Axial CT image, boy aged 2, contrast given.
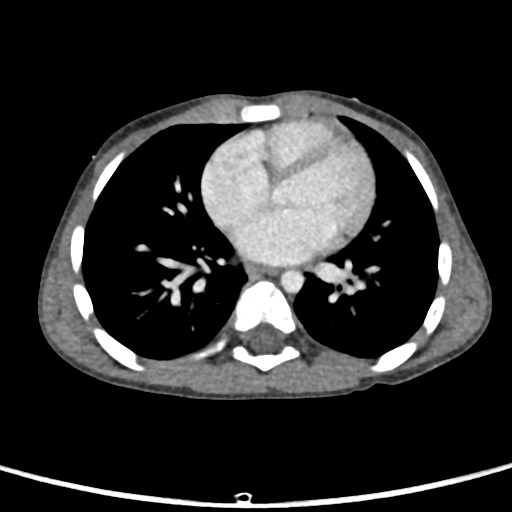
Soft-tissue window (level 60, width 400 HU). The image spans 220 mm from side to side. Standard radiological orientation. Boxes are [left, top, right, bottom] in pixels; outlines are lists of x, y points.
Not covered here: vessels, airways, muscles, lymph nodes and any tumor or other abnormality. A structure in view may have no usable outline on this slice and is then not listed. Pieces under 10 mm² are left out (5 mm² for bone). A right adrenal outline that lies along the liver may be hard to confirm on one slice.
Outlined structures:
Spinal canal: outline 262,324 270,325 275,329 278,334 278,346 274,350 269,352 258,352 253,348 251,343 251,336 253,331 256,327
Right lung: outline 198,124 240,127 213,149 199,177 199,195 205,213 229,244 231,253 213,258 204,253 202,246 192,245 194,251 201,253 193,263 155,254 155,262 176,271 172,277 159,281 162,289 159,299 167,297 171,306 178,308 182,304 180,287 194,276 191,293 194,296 203,293 214,271 212,262 220,267 241,268 246,278 239,287 228,317 206,343 174,357 148,357 115,338 98,318 82,267 84,237 98,198 127,158 168,128 with a hole 178,200 188,208 185,217 181,214 170,216 162,210 164,205 173,207 with a hole 137,243 145,243 153,252 135,252 132,248
Left lung: outline 347,119 377,133 408,164 427,197 437,232 437,277 425,315 404,341 377,355 356,355 320,341 306,328 294,308 297,296 310,280 318,280 330,287 325,297 329,304 364,292 369,284 382,288 382,283 375,277 382,270 379,264 356,267 349,256 340,261 335,259 362,235 376,244 382,239 381,231 394,222 388,217 379,223 376,230 367,226 379,196 378,174 372,155 346,124
Heart: outline 300,120 335,128 360,148 373,173 373,200 364,223 338,249 297,265 269,266 239,254 214,222 204,202 202,176 215,151 231,138 267,126
Thymus: outline 313,114 318,114 332,118 346,128 351,133 352,136 350,136 346,132 337,127 322,121 312,119 311,116
Esophagus: [250, 264, 280, 276]
Bones: [70, 226, 83, 271]; [73, 285, 92, 318]; outline 120,154 122,154 122,157 119,163 97,196 94,198 94,188 99,177 107,165; outline 96,329 102,330 117,342 130,350 135,356 135,362 142,369 138,370 131,368 118,361 109,354 98,341 94,332; outline 237,347 242,347 250,356 253,357 260,355 277,355 280,354 286,347 293,348 298,354 297,356 287,359 267,370 263,370 255,365 237,359 234,356 234,349; outline 262,281 273,284 285,299 294,324 294,328 291,331 284,332 266,320 260,320 254,326 246,330 236,328 236,309 242,294 248,288; [242, 105, 279, 121]; outline 409,343 415,344 415,349 400,364 384,371 377,371 372,368 378,363 383,355 395,348; outline 407,153 412,155 419,162 429,178 436,196 436,207 434,207 414,171 406,154; [424, 297, 444, 332]; [438, 244, 451, 283]
Skin surface: outline 291,90 323,91 367,104 403,123 425,144 443,175 489,281 491,310 478,339 460,355 412,379 342,395 299,399 218,400 158,394 102,381 65,361 49,344 40,325 37,309 40,277 68,200 84,169 103,143 129,122 187,100 214,94 261,95